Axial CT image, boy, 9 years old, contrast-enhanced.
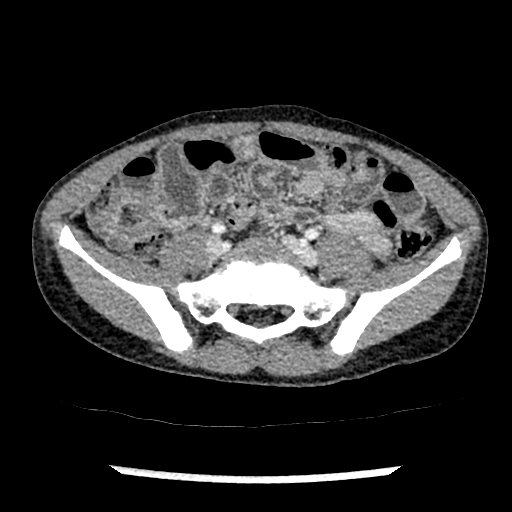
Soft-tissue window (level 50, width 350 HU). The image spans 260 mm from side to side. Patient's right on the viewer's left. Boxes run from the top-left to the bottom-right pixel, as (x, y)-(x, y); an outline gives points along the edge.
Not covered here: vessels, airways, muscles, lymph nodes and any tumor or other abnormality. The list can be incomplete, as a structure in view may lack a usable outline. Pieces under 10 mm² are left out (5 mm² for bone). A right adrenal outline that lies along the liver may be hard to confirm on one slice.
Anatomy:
Small intestine: outline (259, 130) (287, 134) (315, 146) (323, 166) (337, 173) (346, 173) (369, 155) (376, 157) (385, 171) (405, 174) (420, 189) (425, 198) (423, 215) (414, 222) (400, 222) (395, 227) (390, 235) (392, 251) (388, 256) (368, 249) (354, 237) (330, 231) (321, 222) (263, 221) (260, 201) (248, 177) (252, 160) (244, 159) (227, 171) (233, 181) (233, 189) (226, 199) (207, 203) (192, 223) (164, 225) (159, 212) (158, 151) (161, 146) (197, 138) (224, 140); 48.2 cm². Large intestine: outline (141, 155) (150, 157) (157, 168) (157, 211) (165, 232) (161, 251) (148, 260) (134, 259) (110, 248) (90, 229) (84, 213) (86, 204) (97, 190) (106, 181) (117, 186) (122, 166); (226, 197)-(257, 231); (321, 143)-(366, 171); (395, 224)-(434, 262); 22.2 cm². Bones at outline (65, 226) (70, 230) (81, 248) (94, 261) (113, 274) (131, 282) (156, 286) (162, 289) (191, 338) (191, 342) (186, 349) (181, 351) (170, 349) (162, 339) (152, 319) (131, 294) (100, 273) (81, 256) (60, 244) (60, 233); outline (235, 261) (255, 265) (267, 262) (287, 264) (318, 286) (343, 290) (345, 302) (324, 323) (300, 325) (260, 343) (227, 330) (217, 321) (200, 321) (180, 299) (178, 286) (221, 273) with a hole (231, 302) (284, 303) (295, 311) (283, 322) (255, 328) (234, 319) (225, 310); outline (454, 237) (459, 242) (461, 251) (457, 258) (436, 269) (386, 303) (369, 321) (351, 351) (339, 354) (333, 350) (332, 340) (342, 321) (352, 311) (362, 294) (392, 288) (415, 277) (438, 257). Skin surface: outline (271, 104) (310, 108) (379, 132) (431, 160) (472, 193) (487, 227) (484, 284) (471, 323) (448, 349) (421, 361) (328, 385) (276, 387) (239, 384) (168, 373) (126, 361) (86, 341) (53, 313) (40, 291) (34, 272) (32, 228) (42, 199) (60, 178) (103, 150) (174, 118) (207, 110).